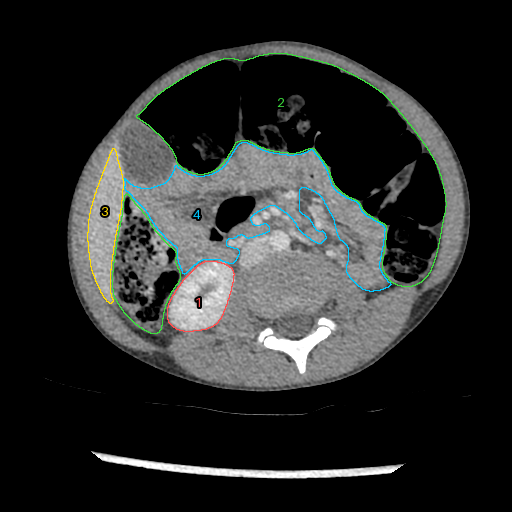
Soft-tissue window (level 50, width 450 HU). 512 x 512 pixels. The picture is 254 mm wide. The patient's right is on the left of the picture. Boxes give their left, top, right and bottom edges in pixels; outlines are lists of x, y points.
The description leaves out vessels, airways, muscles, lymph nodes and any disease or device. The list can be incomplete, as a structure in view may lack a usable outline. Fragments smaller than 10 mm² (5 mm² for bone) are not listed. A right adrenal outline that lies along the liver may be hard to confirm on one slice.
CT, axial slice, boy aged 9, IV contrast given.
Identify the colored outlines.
1: right kidney
2: large intestine
3: liver
4: small intestine
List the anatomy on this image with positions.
- Liver: outline (112, 148) (116, 151) (123, 179) (123, 189) (110, 270) (110, 292) (113, 301) (109, 303) (100, 292) (91, 270) (87, 232) (94, 194)
- Gallbladder: outline (130, 120) (135, 120) (147, 127) (170, 151) (173, 157) (173, 166) (163, 181) (150, 186) (138, 185) (133, 183) (123, 172) (118, 157) (118, 134) (122, 126)
- Small intestine: outline (241, 142) (288, 155) (312, 149) (325, 166) (333, 187) (356, 201) (367, 216) (384, 226) (379, 267) (391, 284) (369, 291) (349, 277) (346, 272) (348, 248) (339, 239) (334, 220) (322, 198) (305, 187) (299, 190) (299, 210) (317, 230) (325, 233) (326, 238) (321, 243) (311, 240) (285, 212) (270, 205) (250, 218) (255, 225) (266, 223) (269, 231) (249, 238) (241, 234) (226, 241) (228, 246) (239, 250) (233, 263) (203, 259) (182, 273) (177, 248) (125, 190) (124, 178) (134, 186) (150, 188) (164, 183) (175, 165) (192, 175) (208, 175) (220, 169)
- Large intestine: outline (126, 193) (176, 252) (180, 279) (167, 300) (161, 329) (157, 333) (150, 333) (135, 324) (113, 295) (113, 262); outline (268, 53) (287, 53) (319, 60) (364, 80) (391, 101) (425, 144) (439, 169) (446, 206) (436, 256) (430, 272) (421, 282) (401, 286) (388, 279) (382, 269) (386, 226) (334, 185) (326, 165) (313, 148) (288, 153) (241, 140) (235, 143) (218, 168) (197, 174) (178, 165) (163, 139) (136, 117) (157, 94) (202, 66) (223, 58) (245, 60)
- Right kidney: outline (204, 261) (221, 262) (233, 270) (231, 291) (223, 314) (216, 324) (206, 329) (193, 331) (176, 329) (167, 319) (168, 303) (182, 280)
- Skeleton: outline (321, 318) (330, 320) (334, 324) (334, 327) (327, 337) (314, 345) (308, 352) (306, 356) (305, 370) (303, 373) (300, 372) (295, 360) (289, 354) (281, 350) (268, 348) (263, 344) (262, 341) (259, 341) (258, 339) (260, 333) (269, 328) (272, 331) (271, 334) (278, 339) (282, 338) (291, 341) (298, 341) (313, 333) (319, 327) (318, 321)
- Outer skin contour: outline (275, 43) (308, 45) (336, 54) (417, 101) (447, 137) (463, 171) (469, 202) (468, 235) (459, 265) (438, 301) (401, 341) (367, 367) (335, 381) (295, 389) (247, 391) (220, 388) (184, 379) (145, 363) (100, 332) (86, 313) (72, 280) (67, 250) (68, 216) (78, 178) (92, 151) (122, 114) (153, 84) (190, 61) (237, 48)